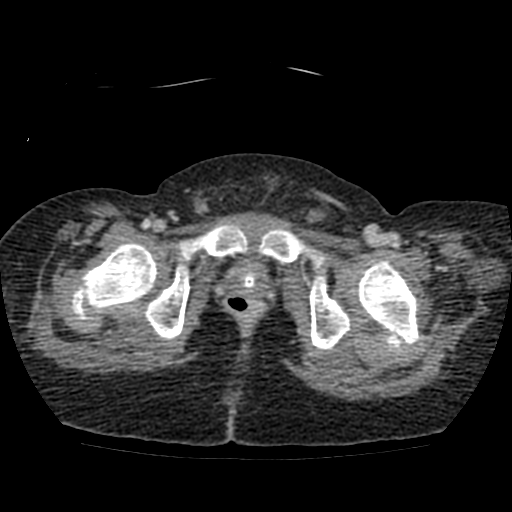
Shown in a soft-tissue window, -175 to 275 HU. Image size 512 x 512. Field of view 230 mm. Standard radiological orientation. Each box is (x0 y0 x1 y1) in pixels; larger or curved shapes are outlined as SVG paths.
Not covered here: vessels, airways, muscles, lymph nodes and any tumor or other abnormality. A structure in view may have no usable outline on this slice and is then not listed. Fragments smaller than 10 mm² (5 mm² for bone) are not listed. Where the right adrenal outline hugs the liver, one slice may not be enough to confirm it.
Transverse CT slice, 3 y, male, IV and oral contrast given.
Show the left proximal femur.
Outline M383 260H388L392 264L416 300L415 320L418 338L412 344H408L395 332L374 319L358 298L361 277L368 268Z.
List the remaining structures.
Right proximal femur: outline M126 243L144 247L153 258L156 273L149 292L139 299L92 309L84 315L75 314L71 308V299L84 276L120 245Z
Rectum: (222 292 253 315)
Urinary bladder: (228 262 270 292)
Other bones: outline M180 266H182L183 270L187 273L189 286L185 303L184 321L181 331L177 335L167 338L161 336L155 330L145 313L149 304L157 299L162 292L173 283L176 271Z; outline M223 224L233 226L245 235L246 248L242 252L226 253L224 255L217 256L208 253L204 247H200L192 252H189L188 259L183 255V244H191Z; (260 230 303 262); (309 277 349 348); (390 337 398 344)
Skin surface: outline M241 153L275 154L312 162L359 186L391 208L432 200H474L495 204L510 214V302L481 375L457 412L439 430L414 439L339 447H192L83 431L63 421L48 404L25 365L1 303V232L33 207L60 194L85 188L144 192L195 163Z